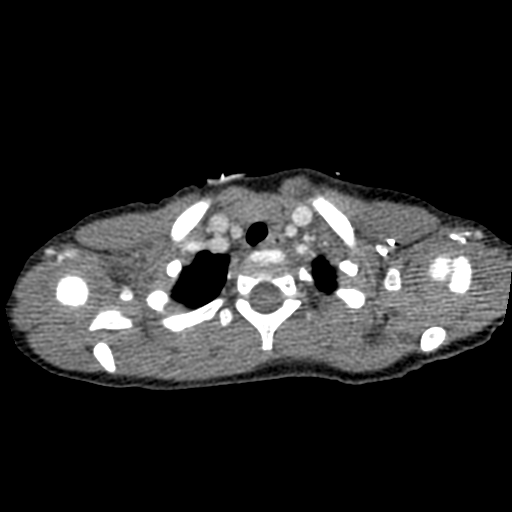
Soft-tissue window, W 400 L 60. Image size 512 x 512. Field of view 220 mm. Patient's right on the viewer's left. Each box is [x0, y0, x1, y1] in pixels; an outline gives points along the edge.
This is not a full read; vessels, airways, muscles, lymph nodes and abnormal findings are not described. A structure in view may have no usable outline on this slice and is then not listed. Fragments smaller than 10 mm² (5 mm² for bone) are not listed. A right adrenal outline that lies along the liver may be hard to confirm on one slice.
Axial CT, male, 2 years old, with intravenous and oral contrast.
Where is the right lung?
At [173, 250, 228, 306].
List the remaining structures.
- Spinal canal: [249, 282, 282, 312]
- Esophagus: [259, 230, 285, 247]
- Left lung: [313, 258, 334, 291]
- Skeleton: [56, 276, 88, 306]; [89, 310, 131, 330]; [93, 342, 115, 371]; [121, 290, 130, 299]; [147, 290, 167, 311]; outline 218,299 220,299 222,303 209,319 205,319 189,327 185,327 179,331 174,331 166,327 163,323 163,320 165,318 172,315 191,312; [166, 259, 181, 277]; outline 202,201 207,202 208,204 203,215 182,239 178,241 175,240 172,237 171,231 177,218 188,208; [220, 310, 231, 325]; outline 287,274 292,277 296,291 291,298 298,300 300,304 273,331 271,348 263,349 261,334 258,329 241,314 236,307 236,303 239,299 243,299 254,311 260,314 273,313 279,309 289,297 272,280; [237, 274, 270, 294]; [251, 251, 282, 261]; [300, 270, 309, 279]; outline 319,197 322,197 325,200 327,200 347,218 352,228 354,241 353,245 350,246 346,243 315,208 313,205 313,201; [337, 288, 364, 308]; [339, 260, 357, 276]; [385, 268, 400, 290]; [421, 327, 445, 350]; [430, 256, 471, 293]
- Outer skin contour: outline 292,168 314,169 404,192 473,220 510,240 511,279 507,300 510,305 493,333 465,352 384,381 353,384 319,378 283,378 183,390 114,387 71,379 39,366 19,347 7,314 8,297 26,261 52,237 86,216 107,208 155,200 224,175 262,174